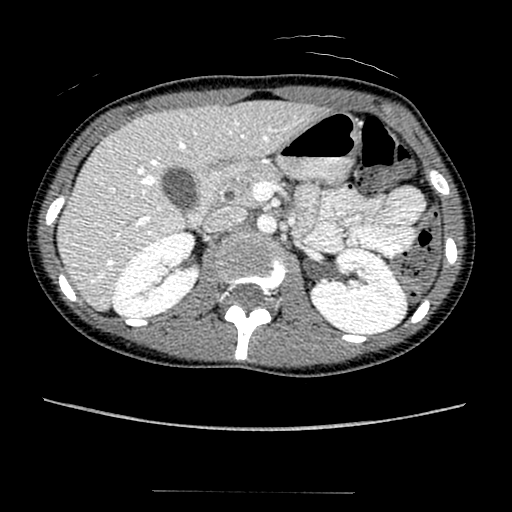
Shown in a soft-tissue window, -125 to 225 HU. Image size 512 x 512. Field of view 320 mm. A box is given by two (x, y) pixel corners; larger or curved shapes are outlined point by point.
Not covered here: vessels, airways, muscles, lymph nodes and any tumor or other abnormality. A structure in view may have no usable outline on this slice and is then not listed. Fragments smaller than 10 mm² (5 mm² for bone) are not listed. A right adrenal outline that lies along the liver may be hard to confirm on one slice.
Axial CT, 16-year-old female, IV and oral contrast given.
Anatomy:
[{"structure": "liver", "location": ["outline (249, 100) (293, 102) (322, 107) (327, 111) (266, 155) (229, 157) (201, 167) (179, 162) (166, 166) (159, 177) (159, 188) (164, 199) (182, 217) (183, 228) (161, 235) (135, 252) (117, 276) (109, 307) (104, 311) (93, 308) (71, 282) (57, 246) (60, 218) (92, 151) (114, 131) (149, 113) (201, 105) (226, 106)"]},
{"structure": "right kidney", "location": ["outline (181, 232) (190, 232) (194, 237) (194, 245) (190, 254) (175, 267) (181, 269) (192, 264) (199, 265) (198, 276) (192, 288) (175, 304) (154, 315) (132, 318) (117, 313) (112, 304) (114, 290) (129, 261) (156, 240)"]},
{"structure": "gallbladder", "location": ["(161, 165)-(198, 211)"]},
{"structure": "duodenum", "location": ["outline (242, 158) (250, 160) (251, 162) (249, 168) (226, 181) (221, 181) (217, 185) (213, 200) (201, 224) (198, 227) (190, 227) (186, 222) (186, 217) (189, 213) (198, 209) (201, 200) (201, 182) (206, 170) (218, 163)"]},
{"structure": "pancreas", "location": ["outline (261, 161) (270, 162) (281, 175) (281, 180) (278, 182) (258, 179) (252, 185) (253, 196) (258, 200) (265, 201) (265, 204) (261, 208) (251, 208) (240, 205) (222, 205) (219, 200) (219, 190) (222, 185) (241, 174) (245, 174) (256, 162)"]},
{"structure": "spinal canal", "location": ["(233, 282)-(263, 308)"]},
{"structure": "stomach", "location": ["outline (334, 112) (346, 112) (351, 115) (358, 132) (357, 151) (345, 180) (337, 185) (325, 185) (317, 181) (295, 181) (286, 177) (276, 164) (277, 152) (300, 131)"]},
{"structure": "small intestine", "location": ["outline (301, 182) (311, 182) (323, 188) (351, 183) (366, 197) (379, 196) (408, 184) (421, 192) (426, 208) (414, 224) (408, 246) (389, 257) (355, 245) (346, 245) (333, 254) (326, 254) (292, 235) (296, 222) (291, 212) (292, 195) (295, 186)"]},
{"structure": "left kidney", "location": ["outline (349, 248) (360, 248) (377, 255) (399, 284) (405, 296) (406, 312) (395, 326) (378, 333) (345, 331) (330, 324) (313, 305) (310, 293) (316, 285) (330, 281) (348, 285) (348, 279) (335, 266) (335, 258) (342, 250)"]},
{"structure": "large intestine", "location": ["outline (366, 114) (372, 114) (384, 120) (408, 148) (416, 163) (416, 172) (412, 179) (376, 195) (366, 195) (356, 185) (356, 173) (361, 153) (359, 126)", "outline (432, 205) (437, 208) (440, 234) (437, 272) (427, 293) (418, 302) (412, 304) (390, 267) (389, 261) (413, 243) (418, 225)"]},
{"structure": "bones", "location": ["outline (61, 197) (63, 198) (63, 203) (53, 221) (48, 224) (46, 222) (46, 214) (48, 212) (49, 207) (56, 199)", "(59, 275)-(75, 300)", "(126, 318)-(146, 326)", "outline (233, 305) (240, 307) (243, 310) (246, 317) (248, 317) (252, 311) (258, 308) (263, 308) (270, 315) (270, 320) (268, 322) (256, 326) (251, 333) (248, 340) (247, 353) (244, 359) (237, 359) (235, 356) (238, 335) (237, 328) (233, 322) (228, 321) (225, 318) (226, 312)", "outline (275, 260) (283, 266) (285, 272) (282, 280) (276, 286) (267, 289) (268, 293) (265, 293) (261, 286) (254, 282) (236, 283) (233, 281) (244, 277) (268, 277) (271, 275) (274, 269) (273, 263)", "(343, 334)-(365, 342)", "(411, 301)-(429, 322)", "outline (432, 171) (439, 174) (447, 183) (448, 192) (446, 194) (437, 190) (432, 183) (430, 175)", "(445, 238)-(457, 263)"]},
{"structure": "skin surface", "location": ["outline (213, 74) (326, 74) (358, 78) (396, 91) (419, 111) (465, 186) (473, 212) (475, 250) (468, 281) (457, 303) (444, 321) (417, 346) (375, 367) (327, 377) (281, 377) (238, 367) (169, 367) (134, 359) (99, 345) (74, 328) (50, 301) (32, 268) (26, 234) (34, 196) (58, 150) (90, 115) (118, 98) (156, 84)"]}]